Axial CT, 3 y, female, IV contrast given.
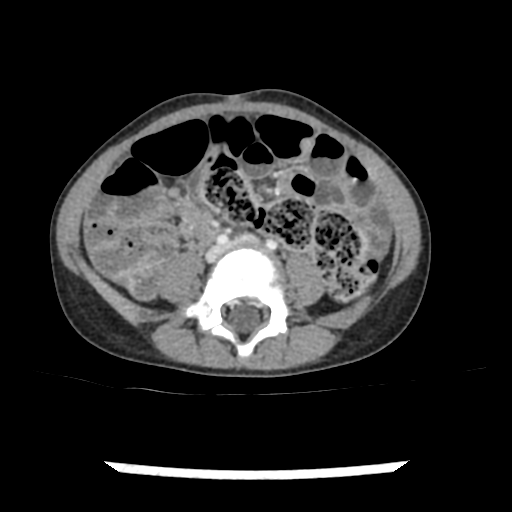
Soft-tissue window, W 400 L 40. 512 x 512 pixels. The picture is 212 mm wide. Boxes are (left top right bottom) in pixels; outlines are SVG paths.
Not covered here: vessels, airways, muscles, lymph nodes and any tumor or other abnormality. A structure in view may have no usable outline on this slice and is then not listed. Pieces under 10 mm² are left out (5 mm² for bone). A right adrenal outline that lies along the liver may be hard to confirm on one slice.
Outlined structures:
| Label | Position |
|---|---|
| Small bowel | outline M210 156L213 160L204 168L199 177L197 195L199 201L212 215L211 225L215 230L216 235L212 243L204 245L195 238H185L184 230L178 217L174 213L160 208L159 202L164 197L173 199L182 198L185 194V186L188 178L195 173Z; outline M259 113L282 115L317 126L349 147L364 162L383 194L393 223V238L383 259L371 252L366 234L352 215L336 207L321 206L292 190L287 184L292 173L289 166L278 167L258 180L245 173L239 158L256 135L254 117Z |
| Large bowel | outline M224 112L243 113L252 122V137L236 161L258 203L263 205L285 196H301L320 208L343 212L357 224L365 238L368 255L380 264L375 282L363 296L347 302L336 301L328 293L321 274L307 253L287 249L250 227L233 225L206 205L199 194V183L214 161L212 154L207 155L194 171L182 176H168L148 168L165 184L157 208L174 216L182 233L181 247L161 266L159 289L152 300L136 298L94 268L83 237L84 210L98 185L120 161L126 157L135 159L129 153L132 143L164 126Z |
| Bone | outline M243 248L260 252L270 261L274 275L270 285L280 290L287 310L285 330L262 338L247 355H241L238 347L249 343L270 320V308L258 298L243 295L225 302L220 307L221 325L231 333L232 339L204 329L196 315H188L186 312L202 297L219 261L230 252Z |
| Body surface (skin) | outline M263 89L297 94L329 111L383 151L415 189L427 216L431 253L423 295L408 324L390 343L365 358L288 377L223 378L187 373L123 359L89 342L64 313L51 267L50 225L56 203L67 183L104 143L167 100L195 93L230 94Z |